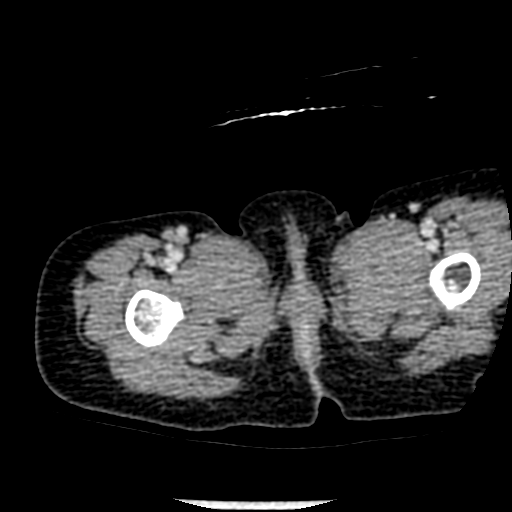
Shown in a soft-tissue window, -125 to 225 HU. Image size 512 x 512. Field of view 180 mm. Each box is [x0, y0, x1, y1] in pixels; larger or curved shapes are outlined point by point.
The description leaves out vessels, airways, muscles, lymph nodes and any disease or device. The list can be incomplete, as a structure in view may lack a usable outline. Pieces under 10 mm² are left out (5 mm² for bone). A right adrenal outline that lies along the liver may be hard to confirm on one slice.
CT, axial slice, girl, younger than 2 years, IV and oral contrast given.
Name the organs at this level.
Right proximal femur and left proximal femur.
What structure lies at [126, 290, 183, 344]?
Right proximal femur.
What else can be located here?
Left proximal femur: [432, 254, 479, 303]
Other bones: [446, 296, 469, 308]
Outer skin contour: outline 462,170 481,170 490,174 510,202 507,208 511,237 511,281 507,300 510,310 475,385 466,398 450,411 377,421 326,412 292,428 188,431 79,408 59,397 40,373 33,338 40,277 57,246 82,228 119,218 180,210 226,221 237,216 257,198 282,190 313,192 347,211 359,212 394,188